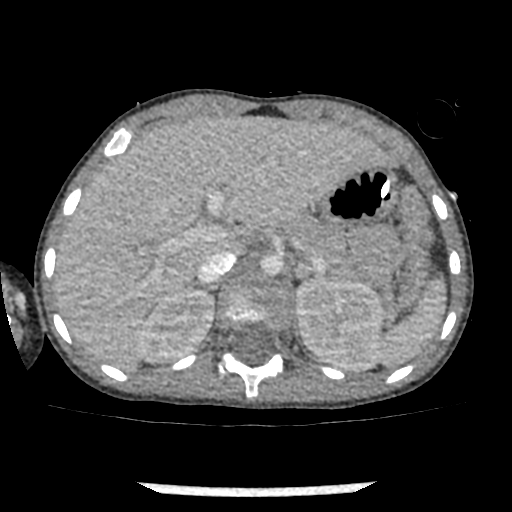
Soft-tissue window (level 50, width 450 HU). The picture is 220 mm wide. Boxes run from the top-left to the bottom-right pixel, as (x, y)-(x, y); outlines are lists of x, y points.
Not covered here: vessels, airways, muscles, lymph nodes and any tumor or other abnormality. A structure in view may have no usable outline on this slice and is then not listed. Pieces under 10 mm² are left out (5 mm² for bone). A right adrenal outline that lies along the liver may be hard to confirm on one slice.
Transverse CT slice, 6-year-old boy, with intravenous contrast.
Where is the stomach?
Outline (372, 167) (391, 172) (397, 180) (398, 193) (391, 209) (381, 217) (358, 222) (336, 222) (325, 217) (319, 205) (323, 194) (346, 176).
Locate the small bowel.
Outline (373, 223) (388, 223) (392, 225) (401, 240) (403, 258) (400, 265) (391, 274) (366, 271) (353, 265) (349, 260) (344, 243) (330, 227) (330, 225) (334, 224) (362, 226).
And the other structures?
Vertebral canal: outline (246, 324) (261, 325) (265, 327) (273, 337) (273, 349) (270, 355) (260, 361) (244, 361) (236, 356) (230, 347) (230, 339) (233, 332) (240, 326)
Liver: outline (216, 117) (267, 117) (339, 126) (363, 136) (399, 165) (372, 165) (348, 173) (325, 189) (305, 210) (268, 227) (245, 232) (243, 241) (247, 252) (244, 255) (229, 251) (208, 254) (187, 283) (160, 299) (145, 316) (134, 342) (139, 365) (132, 369) (108, 363) (78, 342) (60, 313) (55, 292) (55, 268) (64, 232) (90, 184) (144, 134) (166, 124)
Spleen: outline (436, 272) (443, 274) (445, 281) (444, 307) (437, 328) (413, 357) (398, 365) (382, 365) (381, 346) (385, 334) (415, 310); (421, 227)-(435, 248)
Pancreas: outline (300, 214) (312, 216) (339, 239) (351, 266) (362, 272) (385, 275) (390, 279) (395, 299) (395, 315) (387, 328) (383, 326) (382, 298) (373, 288) (360, 281) (335, 276) (316, 253) (284, 228) (283, 223) (286, 220)
Large bowel: outline (406, 183) (413, 185) (420, 192) (430, 212) (430, 220) (418, 233) (421, 245) (429, 253) (430, 275) (416, 305) (402, 314) (399, 310) (399, 298) (405, 275) (405, 247) (398, 203) (401, 188)
Right adrenal: (205, 285)-(217, 290)
Left adrenal: (295, 267)-(316, 278)
Right kidney: outline (186, 288) (201, 290) (213, 300) (214, 314) (206, 334) (189, 352) (172, 361) (151, 362) (142, 359) (136, 351) (136, 341) (145, 319) (160, 301)
Left kidney: outline (316, 277) (356, 282) (378, 295) (382, 317) (375, 366) (362, 371) (347, 369) (322, 359) (303, 343) (296, 315) (296, 290) (302, 282)
Bone: (44, 248)-(56, 277); (53, 314)-(71, 342); (63, 189)-(80, 215); (101, 365)-(126, 381); (104, 128)-(131, 156); (173, 355)-(195, 369); (219, 365)-(224, 373); outline (225, 354) (230, 354) (236, 360) (250, 368) (263, 366) (276, 354) (278, 354) (282, 360) (282, 368) (281, 371) (279, 371) (274, 376) (268, 376) (261, 379) (257, 384) (257, 394) (248, 397) (246, 394) (246, 385) (242, 377) (238, 373) (231, 372) (225, 367) (225, 362) (223, 358); (227, 310)-(257, 319); (322, 367)-(343, 379); (387, 365)-(412, 383); (432, 195)-(447, 219); (441, 312)-(456, 338); (449, 251)-(460, 273)
Body surface (skin): outline (195, 88) (257, 97) (324, 94) (345, 98) (384, 114) (419, 143) (442, 187) (457, 202) (473, 268) (471, 305) (459, 340) (447, 360) (424, 383) (396, 397) (347, 409) (238, 409) (208, 404) (175, 405) (114, 397) (83, 381) (56, 355) (47, 352) (30, 355) (19, 347) (1, 309) (1, 304) (4, 305) (1, 267) (18, 269) (32, 260) (48, 213) (68, 175) (92, 143) (119, 116) (157, 96)